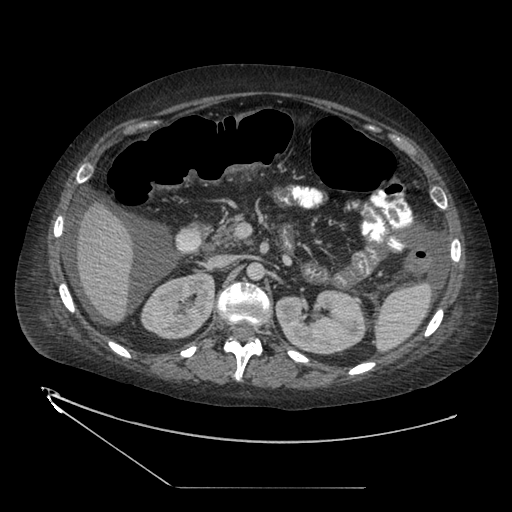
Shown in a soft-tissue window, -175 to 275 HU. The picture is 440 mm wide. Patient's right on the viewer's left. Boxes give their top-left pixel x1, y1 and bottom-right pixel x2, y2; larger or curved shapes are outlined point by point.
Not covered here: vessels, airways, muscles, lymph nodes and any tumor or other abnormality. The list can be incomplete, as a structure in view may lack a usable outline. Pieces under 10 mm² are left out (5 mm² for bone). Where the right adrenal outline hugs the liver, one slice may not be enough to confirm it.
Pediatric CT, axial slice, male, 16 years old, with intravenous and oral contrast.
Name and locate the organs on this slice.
| Organ or tissue | Where |
|---|---|
| Liver | outline [93, 202, 102, 204, 121, 222, 129, 233, 133, 246, 126, 313, 121, 322, 107, 319, 92, 306, 78, 273, 78, 229, 84, 213]; 38.0 cm² |
| Large intestine | outline [265, 106, 285, 109, 296, 123, 289, 147, 271, 165, 232, 171, 214, 184, 199, 182, 193, 177, 170, 190, 155, 189, 143, 207, 130, 208, 114, 201, 104, 181, 104, 170, 111, 156, 122, 146, 184, 114, 197, 113, 217, 119]; outline [330, 114, 347, 119, 393, 150, 399, 164, 393, 180, 374, 191, 364, 193, 334, 191, 318, 183, 309, 166, 309, 130, 317, 118]; x1=403 y1=247 x2=433 y2=276; 129.7 cm² |
| Right kidney | outline [196, 273, 209, 274, 214, 280, 213, 306, 200, 327, 192, 334, 180, 338, 162, 337, 147, 329, 141, 321, 141, 312, 150, 294, 169, 280]; 27.2 cm² |
| Duodenum | x1=174 y1=220 x2=203 y2=254; 5.7 cm² |
| Pancreas | outline [234, 216, 239, 216, 241, 219, 233, 225, 232, 235, 236, 240, 242, 244, 230, 250, 221, 249, 212, 243, 210, 239, 211, 236, 223, 222]; 4.9 cm² |
| Spinal canal | x1=232 y1=321 x2=254 y2=341 |
| Small intestine | x1=270 y1=184 x2=328 y2=210; outline [399, 179, 406, 185, 405, 197, 414, 212, 414, 220, 399, 231, 404, 247, 387, 255, 368, 276, 350, 289, 315, 286, 304, 282, 292, 258, 280, 250, 277, 226, 290, 221, 295, 231, 296, 254, 304, 260, 317, 260, 328, 271, 334, 272, 346, 266, 350, 257, 360, 251, 365, 243, 360, 236, 359, 215, 355, 212, 342, 213, 339, 203, 347, 198, 370, 196]; 52.2 cm² |
| Left kidney | outline [328, 289, 344, 292, 357, 301, 364, 322, 363, 337, 353, 345, 331, 354, 302, 350, 292, 344, 285, 335, 276, 315, 275, 303, 284, 296, 302, 298, 308, 304, 304, 320, 315, 322, 318, 319, 315, 308, 316, 297, 320, 291]; 31.4 cm² |
| Spleen | outline [418, 283, 428, 283, 430, 288, 430, 300, 425, 315, 418, 326, 400, 343, 390, 349, 378, 351, 376, 328, 384, 300, 392, 291]; 18.7 cm² |
| Bones | x1=53 y1=216 x2=63 y2=236; outline [62, 284, 66, 286, 69, 292, 74, 306, 73, 311, 70, 311, 62, 301, 59, 291, 60, 285]; x1=76 y1=164 x2=92 y2=182; outline [111, 341, 127, 350, 130, 356, 125, 357, 115, 352, 108, 344]; x1=180 y1=345 x2=196 y2=357; x1=217 y1=282 x2=270 y2=324; outline [230, 338, 234, 339, 242, 347, 248, 343, 251, 340, 251, 338, 258, 339, 262, 348, 261, 352, 258, 355, 252, 354, 249, 357, 241, 377, 238, 380, 234, 377, 237, 365, 235, 362, 235, 355, 232, 352, 228, 352, 224, 349, 225, 343, 231, 341]; x1=288 y1=350 x2=308 y2=362; outline [367, 362, 374, 363, 372, 368, 358, 374, 352, 375, 349, 373, 349, 371, 352, 368, 361, 363]; outline [440, 309, 443, 315, 439, 325, 429, 335, 424, 335, 431, 319, 435, 313]; x1=428 y1=188 x2=447 y2=208; x1=450 y1=239 x2=460 y2=261 |
| Skin surface | outline [212, 64, 278, 64, 343, 74, 388, 94, 427, 127, 452, 160, 479, 209, 495, 265, 498, 294, 495, 324, 487, 343, 473, 360, 433, 385, 401, 395, 287, 411, 273, 407, 214, 407, 189, 403, 59, 363, 42, 355, 29, 343, 16, 313, 14, 281, 30, 214, 53, 167, 82, 129, 121, 97, 169, 74] |